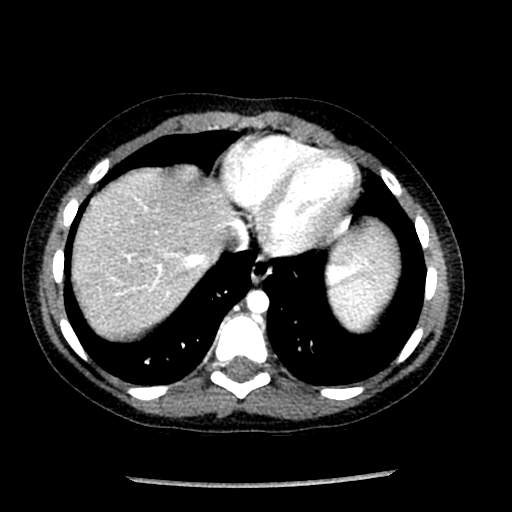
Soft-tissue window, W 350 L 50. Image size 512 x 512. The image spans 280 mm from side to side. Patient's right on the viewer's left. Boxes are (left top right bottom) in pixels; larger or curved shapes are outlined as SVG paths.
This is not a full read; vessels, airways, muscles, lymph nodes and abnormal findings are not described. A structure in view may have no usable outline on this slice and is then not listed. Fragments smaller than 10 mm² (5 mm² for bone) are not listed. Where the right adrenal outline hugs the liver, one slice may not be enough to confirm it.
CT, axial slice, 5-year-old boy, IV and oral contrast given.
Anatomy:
The right lung is at outline M238 252L254 255L249 270V288L221 318L199 362L174 381L134 383L111 373L85 349L66 311L64 294L69 290L86 325L100 339L121 345L152 340L170 330L173 315L222 257Z; outline M202 132H234L236 134V137L216 156L209 167L192 161H174L163 165H138L110 179H106L122 161L160 138L175 134H199Z. Liver at outline M147 167L189 168L213 179L231 206L233 232L221 253L166 317L141 333L111 340L94 330L77 300L71 278L75 238L82 216L98 192L119 177Z. Heart at outline M262 131L339 151L348 156L359 171L360 189L350 211L314 247L299 253L280 257L267 254L250 214L232 198L221 181L222 160L231 145L248 134Z. Spinal canal at (226 358 256 381). Esophagus: (251 256 269 282). The left lung is at outline M370 173L381 180L395 199L413 226L419 242L425 277L417 320L391 360L372 375L345 383L305 381L284 364L268 334L270 296L264 290V283L274 273L275 260L289 259L290 271L296 281L303 268H311L316 261L322 260L321 287L327 309L335 323L351 336H369L389 324L398 314L395 300L404 275L400 239L381 216L355 211L368 189Z with a hole M310 338L314 341V355L307 348Z. The stomach is at (325 262 354 286). Spleen: (332 277 374 324). Skeleton: (52 250 63 281); outline M62 320H65L71 327L79 342L85 358L78 354L65 338L60 326Z; (63 200 77 225); (89 160 108 182); (130 386 165 400); outline M215 371L222 373L227 378L237 383L248 382L261 373H266L269 377V381L259 387L250 390L243 397L240 398L233 392L212 380L211 376Z; (216 315 266 362); (322 387 361 400); (382 170 401 194); (399 329 422 361); (415 217 428 247); (426 267 437 298). Outer skin contour: outline M184 92L251 98L299 97L335 104L379 130L428 183L457 240L463 265V302L457 327L439 363L406 397L371 417L340 427L285 435H206L148 427L122 419L84 397L51 366L30 324L22 286L24 245L36 209L64 164L104 123L144 100Z.